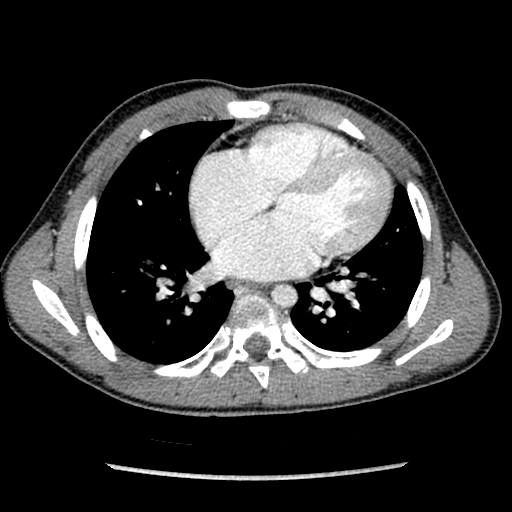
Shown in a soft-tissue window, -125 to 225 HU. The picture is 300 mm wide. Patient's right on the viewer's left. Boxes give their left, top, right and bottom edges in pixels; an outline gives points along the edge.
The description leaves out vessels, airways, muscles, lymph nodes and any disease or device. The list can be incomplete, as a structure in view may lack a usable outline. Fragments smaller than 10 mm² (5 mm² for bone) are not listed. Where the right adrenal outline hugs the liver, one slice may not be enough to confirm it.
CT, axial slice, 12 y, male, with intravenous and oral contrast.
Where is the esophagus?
At left=241, top=281, right=266, bottom=289.
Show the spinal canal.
At left=243, top=332, right=270, bottom=357.
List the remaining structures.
- Right lung: outline (225, 120) (231, 124) (199, 156) (187, 183) (189, 227) (207, 258) (192, 271) (181, 266) (185, 277) (181, 282) (168, 275) (155, 275) (139, 266) (137, 269) (153, 281) (156, 289) (153, 301) (180, 303) (182, 309) (179, 313) (182, 316) (190, 318) (194, 305) (204, 296) (209, 298) (208, 290) (218, 284) (231, 293) (231, 302) (213, 336) (198, 351) (183, 359) (149, 361) (129, 353) (110, 336) (90, 296) (88, 251) (96, 211) (112, 177) (139, 144) (174, 126) with a hole (155, 180) (162, 187) (160, 192) (153, 189) with a hole (143, 257) (153, 259) (156, 266) (150, 268) (143, 264) with a hole (168, 315) (173, 319) (166, 328) (163, 321); about 72.0 cm² on this slice
- Left lung: outline (398, 187) (405, 191) (421, 240) (421, 270) (405, 312) (389, 331) (366, 345) (334, 344) (326, 337) (316, 342) (306, 337) (292, 319) (292, 310) (300, 298) (298, 286) (301, 284) (308, 286) (306, 312) (316, 316) (321, 324) (327, 324) (336, 316) (338, 300) (345, 301) (349, 309) (362, 312) (357, 290) (362, 281) (376, 282) (379, 278) (367, 271) (352, 273) (348, 262) (384, 227) (392, 212); about 29.5 cm² on this slice
- Heart: outline (266, 117) (302, 119) (329, 128) (373, 155) (393, 179) (391, 207) (379, 230) (358, 251) (324, 274) (271, 282) (237, 278) (215, 261) (192, 225) (189, 185) (203, 154) (231, 128); about 90.2 cm² on this slice
- Skeleton: outline (34, 280) (37, 280) (57, 296) (67, 314) (77, 328) (78, 331) (76, 334) (74, 335) (71, 333) (60, 321) (43, 306) (34, 290) (32, 283); outline (93, 198) (95, 200) (95, 211) (89, 234) (87, 251) (85, 258) (80, 266) (76, 267) (74, 259) (74, 242) (77, 225) (82, 211) (87, 203); outline (88, 316) (91, 316) (95, 319) (110, 340) (114, 349) (115, 360) (113, 361) (107, 358) (98, 349) (92, 340) (86, 325) (86, 318); left=139, top=130, right=149, bottom=139; outline (257, 299) (265, 299) (275, 306) (281, 342) (305, 362) (306, 371) (294, 372) (281, 357) (270, 358) (268, 356) (271, 346) (269, 338) (259, 331) (254, 331) (242, 345) (247, 357) (244, 360) (234, 360) (221, 376) (211, 370) (227, 358) (233, 346) (232, 333) (228, 344) (216, 350) (207, 365) (197, 374) (168, 376) (156, 372) (159, 368) (182, 362) (207, 349) (220, 329) (227, 327) (233, 332) (234, 320) (240, 308) (245, 303); left=228, top=101, right=268, bottom=117; left=250, top=366, right=268, bottom=387; outline (282, 325) (294, 332) (297, 332) (310, 343) (323, 350) (331, 352) (352, 352) (366, 349) (378, 349) (379, 353) (372, 360) (357, 366) (321, 368) (312, 363) (300, 350) (287, 341) (284, 335) (285, 331) (282, 329); left=338, top=119, right=363, bottom=138; outline (447, 319) (450, 319) (452, 321) (452, 330) (446, 338) (422, 348) (404, 362) (400, 364) (396, 363) (396, 360) (422, 344); outline (425, 278) (429, 280) (430, 285) (428, 299) (417, 321) (413, 325) (409, 326) (407, 320) (408, 310) (418, 286); outline (409, 183) (416, 187) (425, 202) (430, 219) (430, 234) (428, 238) (420, 229) (414, 209) (410, 201) (408, 195)
- Outer skin contour: outline (194, 78) (240, 86) (293, 82) (330, 86) (364, 97) (401, 120) (427, 151) (459, 219) (497, 286) (501, 316) (497, 334) (486, 354) (454, 377) (366, 403) (276, 415) (201, 417) (163, 413) (124, 403) (79, 380) (23, 341) (12, 328) (1, 299) (1, 258) (33, 218) (85, 138) (113, 109) (148, 88)